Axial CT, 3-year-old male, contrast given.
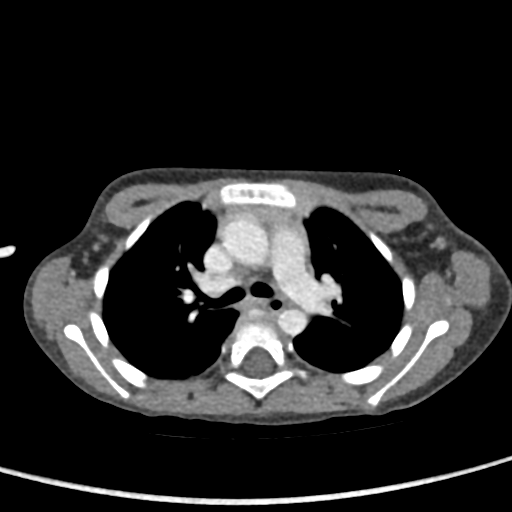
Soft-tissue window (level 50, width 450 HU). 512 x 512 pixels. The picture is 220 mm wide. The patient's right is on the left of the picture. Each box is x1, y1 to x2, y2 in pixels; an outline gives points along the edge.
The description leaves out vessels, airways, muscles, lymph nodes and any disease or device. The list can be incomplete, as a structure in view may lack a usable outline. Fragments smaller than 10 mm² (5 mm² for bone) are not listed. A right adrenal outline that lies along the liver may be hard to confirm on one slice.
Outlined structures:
Right lung: outline [185, 202, 197, 205, 215, 223, 211, 240, 201, 254, 201, 267, 191, 259, 183, 260, 182, 242, 177, 243, 178, 259, 173, 270, 179, 272, 183, 263, 189, 278, 183, 281, 183, 286, 174, 283, 171, 286, 178, 292, 174, 297, 189, 308, 185, 324, 192, 326, 201, 314, 207, 312, 230, 310, 236, 313, 236, 317, 210, 363, 199, 371, 161, 377, 136, 366, 113, 341, 104, 321, 104, 299, 110, 275, 118, 263, 163, 214]
Thymus: outline [242, 206, 279, 209, 296, 214, 299, 218, 306, 240, 304, 240, 297, 230, 285, 225, 278, 225, 265, 222, 249, 211, 240, 211, 229, 220, 222, 223, 225, 215, 230, 209]
Esophagus: outline [278, 296, 286, 296, 289, 298, 292, 306, 284, 309, 278, 314, 271, 314, 267, 311, 257, 308, 245, 311, 242, 308, 243, 302, 248, 298, 270, 300]
Spinal canal: outline [256, 350, 266, 352, 270, 356, 272, 362, 270, 370, 266, 374, 261, 376, 254, 376, 250, 374, 245, 368, 245, 362, 247, 357, 251, 352]
Left lung: outline [323, 209, 332, 210, 348, 220, 371, 243, 401, 287, 401, 314, 391, 342, 361, 366, 344, 371, 311, 363, 294, 344, 296, 337, 313, 322, 322, 319, 332, 320, 352, 332, 354, 330, 354, 325, 336, 310, 344, 305, 345, 299, 345, 274, 340, 261, 337, 258, 333, 261, 338, 277, 330, 271, 318, 274, 314, 266, 307, 224, 315, 212]
Bones: outline [71, 324, 79, 328, 88, 349, 107, 375, 127, 392, 127, 397, 123, 397, 114, 388, 96, 367, 86, 351, 76, 341, 66, 336, 64, 333, 64, 328, 67, 325]; x1=90 y1=313 x2=107 y2=346; x1=94 y1=267 x2=107 y2=297; x1=113 y1=359 x2=145 y2=386; outline [147, 218, 149, 219, 149, 221, 145, 229, 132, 244, 127, 247, 126, 242, 130, 235]; outline [245, 183, 281, 185, 293, 195, 295, 198, 295, 205, 292, 207, 287, 205, 271, 206, 261, 203, 226, 203, 223, 201, 221, 190, 225, 186]; outline [283, 371, 290, 371, 292, 374, 287, 379, 280, 382, 267, 391, 261, 397, 256, 397, 251, 392, 235, 384, 226, 377, 229, 373, 234, 373, 246, 378, 261, 380]; outline [251, 324, 269, 328, 275, 335, 275, 338, 281, 344, 281, 349, 283, 352, 282, 364, 279, 364, 272, 355, 260, 345, 252, 346, 244, 354, 241, 361, 237, 365, 234, 365, 232, 363, 232, 346, 237, 340, 237, 335, 244, 327]; x1=343 y1=366 x2=381 y2=384; outline [440, 320, 444, 320, 448, 323, 448, 328, 446, 331, 430, 340, 413, 364, 393, 384, 390, 385, 384, 391, 378, 401, 375, 404, 370, 403, 368, 400, 388, 384, 410, 362, 422, 345, 428, 328, 434, 322]; x1=371 y1=234 x2=391 y2=260; x1=392 y1=325 x2=411 y2=356; x1=403 y1=278 x2=414 y2=308
Skin surface: outline [158, 167, 372, 171, 407, 178, 425, 189, 510, 273, 510, 319, 484, 351, 451, 382, 411, 407, 384, 415, 344, 417, 292, 426, 260, 426, 148, 416, 106, 403, 72, 382, 38, 345, 25, 318, 25, 290, 35, 268, 80, 229, 108, 185, 130, 172]